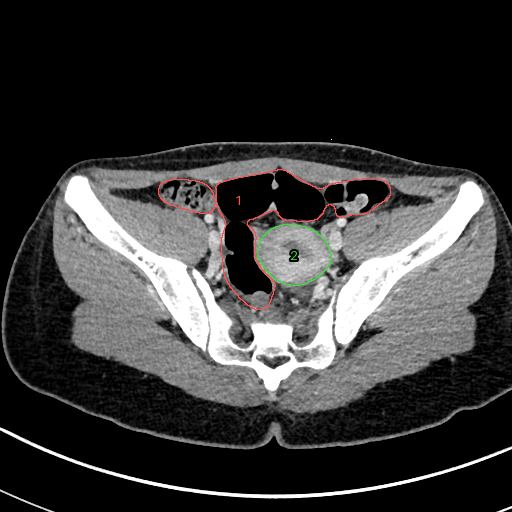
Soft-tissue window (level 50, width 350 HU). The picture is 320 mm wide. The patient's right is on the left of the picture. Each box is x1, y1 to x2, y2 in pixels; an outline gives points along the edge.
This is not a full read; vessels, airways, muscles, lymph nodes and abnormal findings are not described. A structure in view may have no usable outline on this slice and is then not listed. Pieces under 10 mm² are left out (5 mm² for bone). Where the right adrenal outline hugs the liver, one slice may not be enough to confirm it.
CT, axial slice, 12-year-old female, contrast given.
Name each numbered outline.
1: large intestine
2: uterus and cervix
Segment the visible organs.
Large intestine: outline [277, 169, 286, 170, 317, 188, 353, 179, 378, 178, 389, 184, 390, 195, 364, 214, 339, 217, 329, 204, 317, 219, 309, 221, 285, 220, 275, 210, 250, 219, 247, 224, 256, 236, 255, 258, 275, 285, 269, 305, 254, 309, 238, 297, 224, 276, 221, 237, 225, 221, 217, 206, 215, 204, 209, 213, 176, 207, 160, 198, 158, 188, 170, 179, 195, 180, 206, 184, 215, 198, 215, 186, 219, 182]; 43.7 cm²
Uterus and cervix: outline [282, 224, 296, 224, 310, 228, 327, 243, 331, 260, 328, 267, 315, 279, 299, 285, 285, 284, 272, 277, 261, 264, 257, 256, 260, 239, 268, 230]; 13.8 cm²
Bones: outline [75, 176, 87, 179, 104, 209, 138, 243, 159, 256, 176, 259, 186, 266, 207, 315, 206, 300, 192, 272, 196, 270, 200, 274, 215, 303, 231, 321, 227, 335, 242, 350, 254, 340, 252, 325, 256, 323, 290, 326, 291, 340, 302, 348, 309, 345, 317, 335, 319, 320, 330, 304, 332, 321, 336, 320, 339, 293, 363, 262, 394, 254, 418, 239, 443, 217, 466, 182, 473, 182, 479, 188, 483, 202, 447, 248, 396, 281, 347, 343, 337, 340, 336, 325, 331, 325, 335, 351, 326, 366, 294, 368, 274, 390, 270, 390, 252, 367, 215, 360, 208, 350, 209, 332, 205, 349, 196, 345, 166, 307, 144, 271, 89, 230, 65, 200, 67, 186] with a hole [274, 350, 289, 355, 291, 359, 272, 369, 255, 358, 259, 353]
Skin surface: outline [207, 142, 343, 143, 428, 164, 463, 168, 480, 176, 497, 196, 511, 221, 510, 393, 477, 409, 464, 411, 434, 429, 391, 441, 320, 449, 289, 449, 269, 444, 247, 451, 223, 451, 191, 447, 131, 431, 52, 399, 22, 382, 1, 352, 1, 294, 24, 235, 61, 176, 84, 160, 148, 154]